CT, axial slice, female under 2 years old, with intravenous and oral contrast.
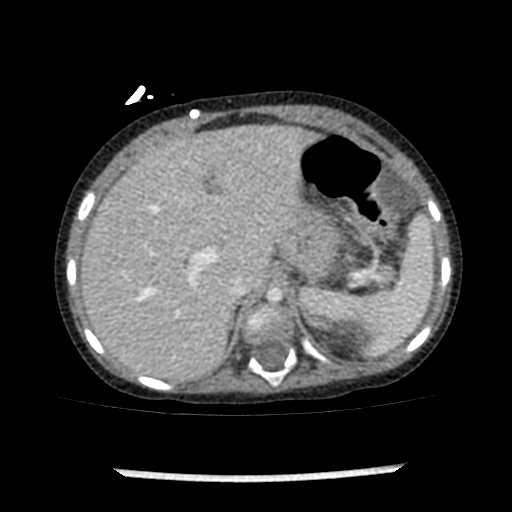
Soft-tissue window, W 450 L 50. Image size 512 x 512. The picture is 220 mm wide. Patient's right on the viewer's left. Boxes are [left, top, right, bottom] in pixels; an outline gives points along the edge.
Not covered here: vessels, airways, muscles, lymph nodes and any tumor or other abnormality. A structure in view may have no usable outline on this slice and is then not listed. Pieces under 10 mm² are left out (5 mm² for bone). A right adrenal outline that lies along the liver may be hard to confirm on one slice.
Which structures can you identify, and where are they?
The vertebral canal is at outline 267,339 279,340 287,349 287,354 283,363 276,368 269,368 261,364 256,357 256,351 259,345. The liver is at outline 248,124 264,127 286,125 323,134 303,146 297,160 297,189 308,203 308,209 300,219 275,236 271,263 257,287 235,304 223,352 213,366 185,380 156,377 128,367 103,343 90,321 84,302 81,258 96,213 118,178 152,151 195,132; area 74.4 cm². Spleen at outline 422,213 426,213 429,220 433,254 432,287 427,309 417,327 401,343 383,355 366,358 359,351 369,339 362,326 353,320 335,322 308,312 300,299 300,289 312,285 359,297 392,290 400,281 410,243 408,225; area 13.4 cm². The stomach is at outline 312,210 327,213 335,221 340,231 340,243 332,268 325,278 314,283 310,283 308,278 286,259 276,255 276,238 301,221; area 5.9 cm². The pancreas is at [379, 265, 395, 285]. Large bowel: outline 331,132 345,134 363,148 382,157 382,171 375,183 375,191 383,204 399,215 397,233 390,241 378,240 356,221 351,216 351,203 347,199 325,199 302,181 299,161 302,150; area 10.8 cm². Left adrenal: [298, 302, 312, 326]. The bone is at [68, 262, 74, 281]; [78, 193, 93, 219]; [86, 332, 101, 351]; [142, 378, 166, 388]; outline 291,349 294,352 295,361 289,367 283,379 276,386 272,385 259,373 254,371 249,365 251,359 253,358 261,366 261,369 264,372 274,373 282,371 286,367 284,364; [304, 340, 324, 360]; [410, 330, 427, 349]; [428, 201, 439, 218]; [443, 259, 449, 282]. Body surface (skin) at outline 280,91 330,96 360,106 394,128 431,169 449,201 461,246 459,293 444,333 432,351 399,379 323,399 190,403 173,398 138,397 113,387 100,378 80,354 66,328 56,295 56,241 75,184 95,154 115,134 151,112 195,100 230,100 237,96.